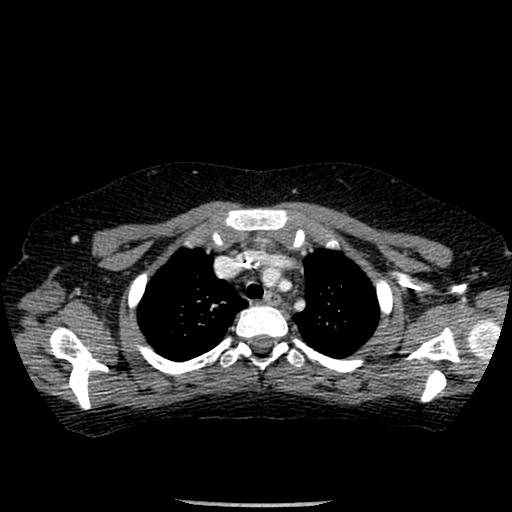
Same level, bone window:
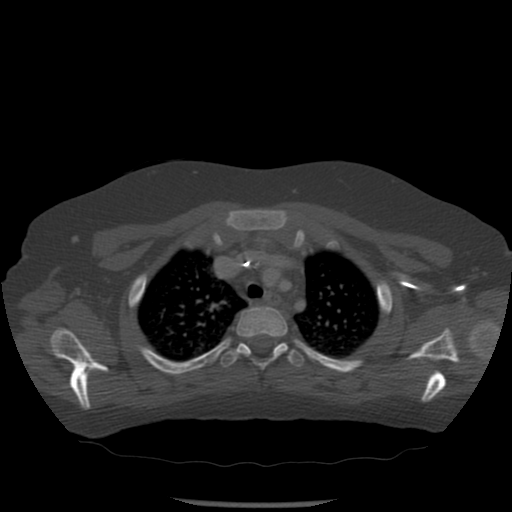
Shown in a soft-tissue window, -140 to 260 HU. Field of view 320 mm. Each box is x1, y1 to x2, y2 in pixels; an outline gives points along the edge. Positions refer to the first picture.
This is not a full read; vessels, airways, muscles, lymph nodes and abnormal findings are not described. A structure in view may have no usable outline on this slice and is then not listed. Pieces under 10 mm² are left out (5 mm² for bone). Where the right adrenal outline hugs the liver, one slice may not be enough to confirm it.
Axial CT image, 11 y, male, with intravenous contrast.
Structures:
Spinal canal at x1=251 y1=337 x2=271 y2=351. Right lung at outline [180, 250, 199, 250, 209, 257, 209, 274, 228, 284, 246, 305, 233, 315, 212, 347, 205, 350, 200, 342, 186, 359, 171, 359, 163, 355, 142, 330, 138, 307, 150, 281] with a hole [220, 299, 225, 299, 229, 305, 219, 311, 208, 312, 207, 306]. Left lung at outline [323, 250, 336, 252, 354, 264, 369, 282, 377, 302, 377, 323, 371, 334, 346, 355, 332, 355, 311, 345, 294, 319, 305, 310, 307, 303, 304, 261]. Esophagus: x1=265 y1=291 x2=282 y2=306. Skeleton at outline [58, 328, 69, 330, 86, 348, 91, 357, 107, 368, 106, 371, 99, 369, 88, 369, 86, 371, 88, 376, 87, 394, 89, 400, 89, 407, 87, 408, 80, 404, 77, 396, 69, 385, 73, 365, 68, 360, 57, 357, 52, 351, 50, 339, 54, 331]; outline [140, 276, 145, 276, 146, 278, 145, 287, 140, 298, 131, 306, 128, 302, 130, 289, 134, 281]; outline [228, 338, 230, 340, 229, 345, 221, 351, 222, 354, 229, 350, 234, 350, 241, 342, 249, 348, 250, 353, 247, 355, 244, 353, 239, 353, 235, 360, 227, 366, 224, 366, 220, 362, 220, 356, 218, 355, 213, 361, 207, 361, 196, 369, 185, 371, 179, 374, 171, 374, 158, 369, 145, 358, 141, 350, 142, 348, 149, 348, 157, 355, 171, 362, 181, 363, 196, 358, 212, 350]; x1=226 y1=210 x2=286 y2=230; x1=236 y1=306 x2=287 y2=337; outline [282, 342, 284, 342, 287, 345, 287, 349, 285, 351, 283, 351, 276, 358, 269, 361, 264, 367, 261, 367, 255, 363, 266, 362, 272, 357, 274, 348]; x1=288 y1=350 x2=304 y2=365; x1=294 y1=230 x2=304 y2=246; outline [294, 340, 300, 341, 315, 352, 329, 358, 335, 360, 359, 360, 360, 363, 350, 371, 342, 372, 335, 369, 331, 369, 323, 365, 316, 359, 311, 359, 296, 344]; x1=327 y1=240 x2=337 y2=247; x1=376 y1=284 x2=392 y2=312; outline [446, 328, 449, 329, 451, 332, 453, 344, 457, 351, 457, 357, 459, 359, 458, 361, 455, 362, 446, 358, 408, 358, 412, 353, 417, 351, 425, 342, 435, 338]; x1=422 y1=371 x2=445 y2=401; x1=468 y1=322 x2=499 y2=359. Outer skin contour at outline [172, 161, 207, 162, 259, 170, 329, 161, 361, 164, 381, 170, 456, 206, 498, 232, 511, 250, 510, 299, 489, 360, 473, 390, 449, 422, 439, 429, 420, 429, 349, 419, 177, 418, 134, 425, 101, 437, 82, 435, 67, 427, 42, 396, 24, 364, 1, 296, 1, 283, 20, 256, 30, 226, 41, 214, 126, 174].